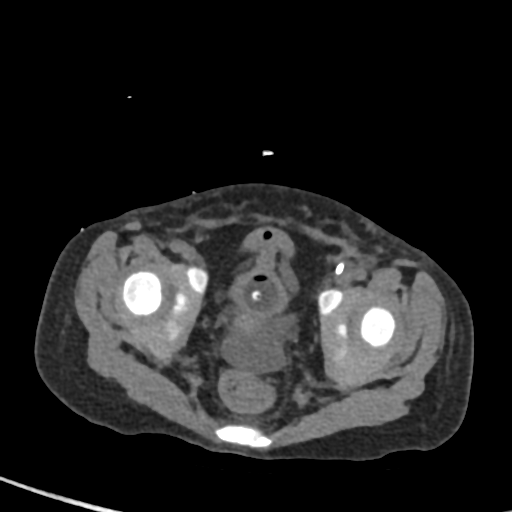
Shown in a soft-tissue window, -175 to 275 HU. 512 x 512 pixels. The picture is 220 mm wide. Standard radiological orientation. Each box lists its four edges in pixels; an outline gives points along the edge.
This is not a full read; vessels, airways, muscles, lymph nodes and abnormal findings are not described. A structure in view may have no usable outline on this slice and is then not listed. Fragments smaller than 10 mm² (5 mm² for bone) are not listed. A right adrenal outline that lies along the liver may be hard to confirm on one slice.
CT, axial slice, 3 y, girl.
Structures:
| Label | Position |
|---|---|
| Urinary bladder | outline (259, 228) (281, 230) (293, 244) (291, 256) (278, 251) (274, 257) (275, 272) (285, 288) (288, 299) (285, 307) (271, 317) (248, 313) (239, 307) (229, 295) (230, 286) (236, 277) (251, 270) (256, 263) (257, 254) (252, 251) (243, 251) (240, 246) (248, 234); 6.7 cm² |
| Rectum | left=218, top=369, right=276, bottom=414; 3.8 cm² |
| Uterus and cervix | left=234, top=315, right=261, bottom=333 |
| Right femoral head | left=124, top=272, right=161, bottom=313; 2.4 cm² |
| Left femoral head | left=360, top=307, right=394, bottom=347; 2.1 cm² |
| Other bones | left=174, top=294, right=185, bottom=311; left=187, top=268, right=205, bottom=291; left=216, top=426, right=270, bottom=446; left=320, top=291, right=341, bottom=313 |
| Skin surface | outline (239, 183) (290, 186) (334, 199) (421, 250) (454, 281) (470, 311) (474, 353) (466, 410) (450, 437) (428, 449) (366, 461) (253, 459) (211, 451) (165, 435) (126, 434) (108, 429) (75, 413) (48, 388) (36, 364) (36, 329) (50, 275) (70, 240) (86, 227) (124, 212) |